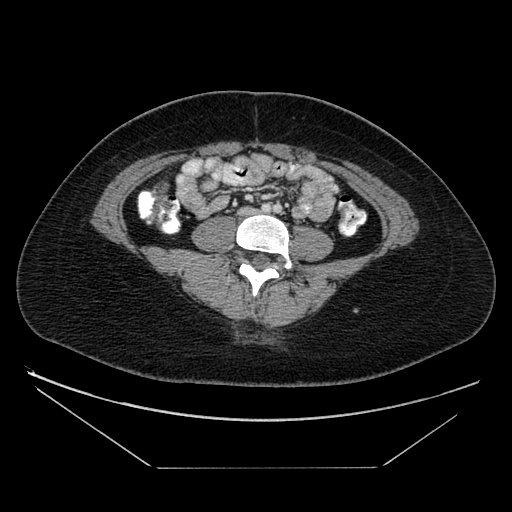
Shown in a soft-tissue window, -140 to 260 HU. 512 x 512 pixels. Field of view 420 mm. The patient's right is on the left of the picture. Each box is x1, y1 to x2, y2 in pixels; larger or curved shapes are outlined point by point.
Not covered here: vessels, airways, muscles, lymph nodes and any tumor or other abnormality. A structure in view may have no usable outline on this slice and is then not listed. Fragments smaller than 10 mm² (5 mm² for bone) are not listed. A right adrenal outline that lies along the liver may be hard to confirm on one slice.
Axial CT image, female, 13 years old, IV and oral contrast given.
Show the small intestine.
Outline [256, 152, 267, 154, 274, 161, 316, 166, 332, 175, 339, 190, 334, 195, 335, 203, 329, 218, 324, 222, 315, 222, 307, 216, 297, 219, 292, 216, 291, 207, 301, 194, 305, 181, 303, 177, 291, 181, 284, 175, 272, 176, 253, 186, 219, 182, 215, 189, 203, 191, 202, 194, 207, 200, 228, 194, 229, 203, 200, 219, 176, 193, 175, 176, 190, 158, 219, 156, 227, 163, 237, 155, 249, 156].
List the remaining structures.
- Large intestine: outline [160, 181, 167, 181, 169, 183, 168, 191, 175, 194, 179, 200, 177, 216, 180, 228, 175, 234, 165, 234, 154, 230, 144, 222, 138, 213, 139, 193, 151, 184]; outline [344, 195, 350, 196, 357, 206, 367, 213, 366, 221, 351, 236, 345, 236, 341, 234, 337, 225, 338, 199]
- Skeleton: outline [256, 215, 272, 216, 285, 226, 288, 233, 288, 256, 286, 258, 280, 253, 272, 253, 258, 249, 247, 249, 238, 244, 236, 241, 236, 234, 239, 226, 245, 219]; outline [243, 263, 249, 265, 257, 272, 262, 272, 271, 267, 279, 275, 276, 278, 268, 278, 265, 280, 259, 287, 257, 293, 254, 295, 252, 293, 251, 282, 246, 276, 240, 273, 239, 271, 239, 268]; x1=285 y1=261 x2=291 y2=268
- Outer skin contour: outline [218, 90, 288, 92, 318, 98, 374, 123, 414, 152, 451, 190, 489, 251, 495, 273, 495, 295, 482, 327, 464, 343, 379, 379, 337, 387, 263, 389, 151, 381, 101, 365, 36, 334, 20, 311, 16, 273, 26, 239, 56, 189, 90, 149, 123, 123, 167, 102]